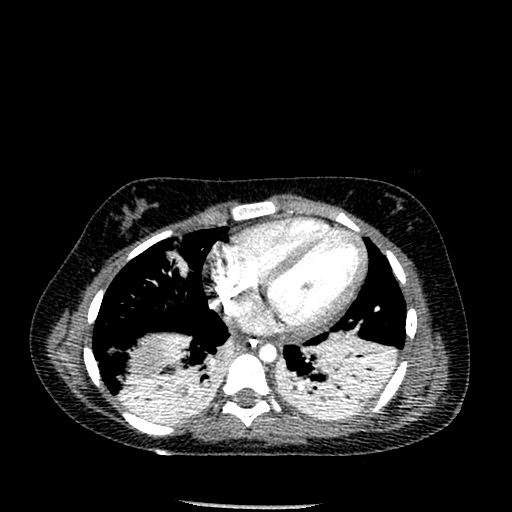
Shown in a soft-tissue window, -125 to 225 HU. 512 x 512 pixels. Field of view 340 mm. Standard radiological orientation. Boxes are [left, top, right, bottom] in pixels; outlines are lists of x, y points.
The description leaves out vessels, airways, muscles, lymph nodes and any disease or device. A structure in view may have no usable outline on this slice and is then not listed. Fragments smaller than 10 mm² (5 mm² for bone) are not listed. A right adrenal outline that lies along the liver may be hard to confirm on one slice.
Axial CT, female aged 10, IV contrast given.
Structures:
[{"structure": "right breast", "location": ["outline 156,177 211,182 217,188 217,199 209,207 155,229 95,263 81,263 77,254 79,241 100,206 122,186 135,180"]},
{"structure": "right lung", "location": ["outline 213,228 225,228 226,231 205,256 200,272 201,285 207,307 227,329 225,340 215,347 214,352 206,351 201,361 196,363 190,358 193,337 177,330 146,331 123,349 112,345 107,353 123,356 123,364 115,376 119,388 113,393 102,377 92,343 94,326 110,284 131,260 165,240 169,246 163,251 167,266 161,272 184,281 193,271 180,252 184,237 with a hole 170,298 174,304 163,311 161,305"]},
{"structure": "liver", "location": ["outline 151,334 164,336 167,339 168,357 166,363 163,368 154,375 146,376 134,373 128,366 130,354 134,346 141,338"]},
{"structure": "heart", "location": ["outline 277,214 310,216 349,230 362,239 368,257 363,283 347,307 321,330 290,340 248,333 224,323 210,305 201,279 209,251 226,232 251,220"]},
{"structure": "spinal canal", "location": ["outline 246,388 251,389 258,396 256,403 253,405 242,405 237,403 235,400 236,393"]},
{"structure": "esophagus", "location": ["outline 247,336 255,336 259,339 260,346 256,351 247,351 245,349 243,342"]},
{"structure": "left breast", "location": ["outline 307,177 365,178 405,190 423,205 435,222 447,255 447,270 436,273 421,268 359,216 339,205 301,195 296,190 296,184"]},
{"structure": "left lung", "location": ["[315, 337, 321, 341]", "outline 368,241 387,261 405,304 403,327 405,334 401,347 362,337 360,335 364,322 362,317 359,319 349,317 345,321 345,326 337,326 358,297 366,281 370,263 366,245"]},
{"structure": "bones", "location": ["outline 86,348 91,352 97,365 99,375 97,384 92,380 86,368 84,361 84,350", "outline 100,291 102,293 102,297 97,314 94,319 88,321 87,315 90,304 96,294", "outline 125,414 138,418 141,421 150,421 156,425 168,427 171,429 171,431 169,433 161,435 143,432 127,421 124,416", "outline 161,234 167,235 154,242 138,254 129,257 129,254 140,244 146,240", "outline 259,401 264,401 269,406 269,409 257,415 249,425 246,425 237,416 225,412 223,410 223,407 228,402 233,402 241,408 252,408", "outline 245,355 252,356 261,364 263,368 265,382 269,389 268,393 257,394 250,387 243,387 232,394 227,394 224,391 224,386 228,379 228,371 231,364 241,356", "outline 261,202 271,202 274,207 273,212 244,219 236,219 234,217 233,210 236,207 247,204 257,204", "[272, 401, 279, 410]", "[336, 213, 358, 230]", "outline 403,364 405,364 405,370 397,389 385,404 376,411 375,410 388,384", "outline 387,252 390,252 401,266 405,274 405,280 403,282 395,274 388,259", "[407, 309, 416, 333]"]},
{"structure": "skin surface", "location": ["outline 301,176 355,176 388,182 413,195 434,220 457,282 469,337 467,390 458,411 443,428 407,447 370,455 157,455 101,437 77,423 58,406 34,368 29,346 30,325 45,287 91,216 110,195 125,184 143,178 245,180"]}]